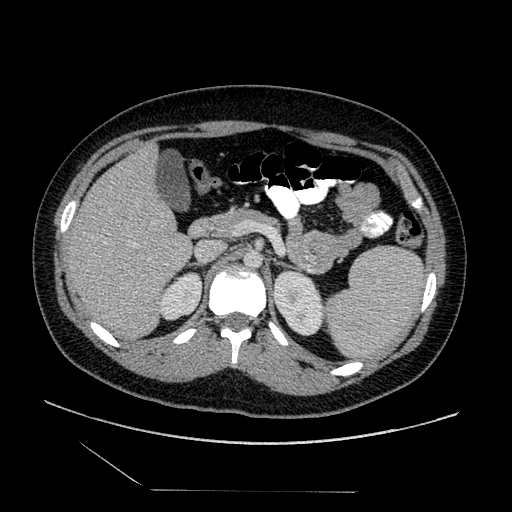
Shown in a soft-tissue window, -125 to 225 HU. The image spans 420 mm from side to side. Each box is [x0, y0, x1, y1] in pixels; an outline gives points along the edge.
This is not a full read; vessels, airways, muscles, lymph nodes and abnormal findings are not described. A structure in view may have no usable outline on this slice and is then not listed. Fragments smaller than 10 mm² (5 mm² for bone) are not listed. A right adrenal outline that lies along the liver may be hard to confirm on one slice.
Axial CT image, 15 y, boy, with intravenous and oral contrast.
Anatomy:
[{"structure": "liver", "location": ["outline 147,142 158,148 153,190 173,217 176,230 191,238 192,250 182,267 159,291 160,317 157,324 145,335 123,341 94,319 83,306 69,274 67,247 76,212 93,185 110,168"], "area": "104.2 cm²"},
{"structure": "gallbladder", "location": ["[155, 148, 189, 211]"], "area": "11.1 cm²"},
{"structure": "right kidney", "location": ["[160, 273, 201, 317]"], "area": "9.4 cm²"},
{"structure": "right adrenal gland", "location": ["[183, 262, 204, 269]"]},
{"structure": "large intestine", "location": ["outline 192,157 197,157 203,161 212,173 221,177 224,183 218,188 211,189 203,196 198,195 194,190 186,165 187,160", "[395, 208, 424, 248]"], "area": "12.1 cm²"},
{"structure": "duodenum", "location": ["[187, 217, 210, 238]"], "area": "2.6 cm²"},
{"structure": "pancreas", "location": ["outline 244,209 254,210 268,216 274,219 278,224 274,226 257,219 247,217 234,221 231,224 231,229 229,232 223,236 219,236 212,231 212,222 210,220 211,216"], "area": "5.6 cm²"},
{"structure": "spinal canal", "location": ["[225, 311, 248, 331]"]},
{"structure": "small intestine", "location": ["outline 291,140 360,159 363,164 361,178 378,187 380,207 393,218 393,223 384,233 365,239 321,274 311,274 289,258 285,245 286,224 263,186 260,183 233,184 225,173 227,166 240,157 255,150 279,153"], "area": "83.5 cm²"},
{"structure": "left adrenal gland", "location": ["outline 273,258 290,264 300,270 282,265 274,261 272,259"]},
{"structure": "left kidney", "location": ["[274, 271, 323, 335]"], "area": "15.8 cm²"},
{"structure": "spleen", "location": ["outline 387,245 405,248 420,258 424,271 421,299 409,322 394,338 365,359 351,359 341,353 332,341 326,322 326,300 349,287 349,270 360,254"], "area": "53.6 cm²"},
{"structure": "bones", "location": ["outline 72,201 75,202 75,210 69,224 63,231 61,229 62,214 68,203", "outline 92,322 98,324 111,334 118,345 112,345 96,334 91,327", "outline 191,328 195,331 187,341 182,343 174,342 175,338 182,332", "[209, 272, 265, 316]", "outline 225,328 233,332 239,332 243,329 248,329 250,332 250,336 244,339 239,345 237,350 237,358 234,363 232,362 231,342 227,337 223,337 221,335 222,330", "outline 271,322 283,334 287,342 286,345 281,344 274,337 269,325", "[332, 362, 361, 375]", "[412, 199, 420, 207]", "outline 432,273 435,276 435,291 427,306 422,310 423,296 426,283 429,275"]},
{"structure": "skin surface", "location": ["outline 229,84 303,88 370,106 410,129 435,159 451,191 463,227 467,257 465,284 455,323 443,348 431,365 404,388 353,411 318,419 279,421 173,409 108,387 77,368 56,346 36,297 32,241 40,203 57,169 83,138 123,110 174,92"]}]